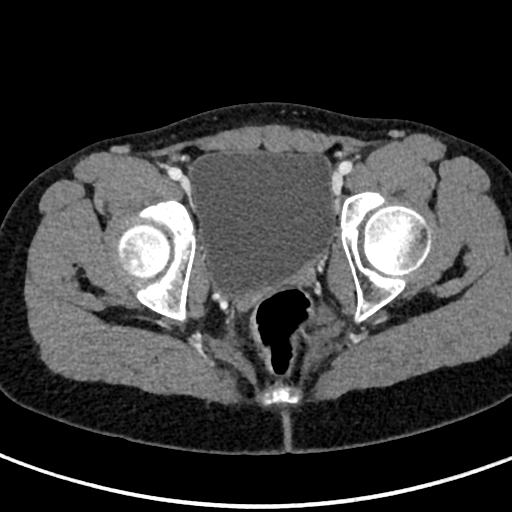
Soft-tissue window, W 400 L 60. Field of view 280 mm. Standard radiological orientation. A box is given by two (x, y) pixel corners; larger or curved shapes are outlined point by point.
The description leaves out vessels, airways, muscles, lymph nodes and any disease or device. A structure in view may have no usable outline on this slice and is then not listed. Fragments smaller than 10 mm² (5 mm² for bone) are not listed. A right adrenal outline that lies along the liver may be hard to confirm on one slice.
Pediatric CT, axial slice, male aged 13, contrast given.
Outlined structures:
Urinary bladder: outline (222, 150) (319, 153) (329, 159) (331, 172) (335, 228) (326, 248) (291, 277) (238, 297) (220, 295) (210, 281) (190, 176) (190, 168) (199, 156). Rectum at outline (287, 286) (299, 286) (309, 293) (314, 302) (314, 316) (301, 341) (292, 373) (288, 377) (276, 379) (268, 372) (256, 349) (250, 334) (249, 318) (252, 307) (258, 300). Right femoral head: outline (137, 224) (148, 224) (158, 229) (166, 237) (170, 247) (167, 264) (160, 271) (149, 277) (137, 277) (128, 273) (121, 266) (117, 257) (117, 248) (122, 234) (125, 230). Left femoral head at outline (394, 205) (417, 212) (426, 222) (431, 234) (425, 259) (416, 268) (402, 274) (391, 274) (378, 269) (369, 261) (364, 252) (365, 227) (368, 220) (377, 211). The other bones are at outline (171, 200) (185, 208) (192, 224) (192, 235) (195, 241) (186, 292) (185, 316) (181, 320) (154, 310) (137, 297) (140, 290) (160, 281) (175, 256) (174, 233) (164, 223) (150, 217) (142, 217) (140, 213) (150, 206); (266, 389)-(297, 402); outline (364, 192) (377, 193) (384, 200) (378, 206) (368, 210) (356, 226) (356, 246) (360, 263) (363, 268) (382, 277) (403, 280) (404, 285) (392, 299) (358, 321) (356, 319) (358, 307) (356, 283) (342, 243) (341, 217) (344, 202) (348, 198). The outer skin contour is at outline (252, 102) (290, 102) (372, 119) (411, 120) (480, 146) (510, 166) (510, 401) (462, 423) (386, 445) (326, 455) (290, 454) (254, 459) (176, 453) (91, 435) (39, 417) (1, 395) (0, 223) (1, 215) (24, 187) (53, 164) (95, 142) (150, 130) (208, 110).